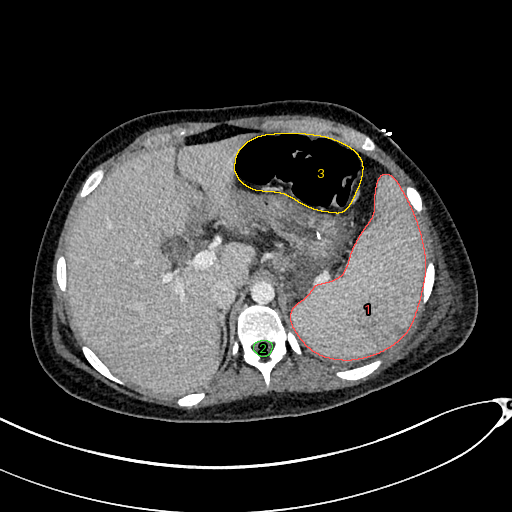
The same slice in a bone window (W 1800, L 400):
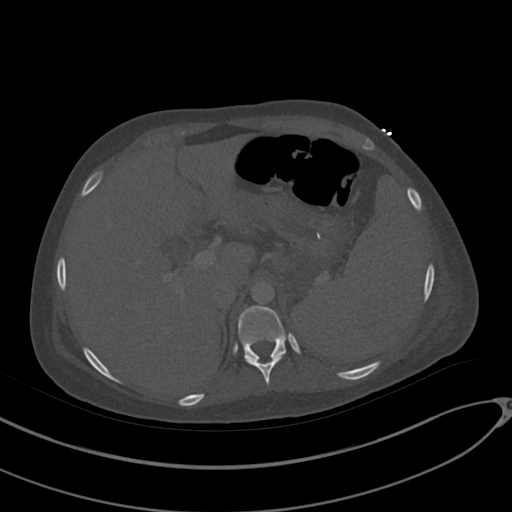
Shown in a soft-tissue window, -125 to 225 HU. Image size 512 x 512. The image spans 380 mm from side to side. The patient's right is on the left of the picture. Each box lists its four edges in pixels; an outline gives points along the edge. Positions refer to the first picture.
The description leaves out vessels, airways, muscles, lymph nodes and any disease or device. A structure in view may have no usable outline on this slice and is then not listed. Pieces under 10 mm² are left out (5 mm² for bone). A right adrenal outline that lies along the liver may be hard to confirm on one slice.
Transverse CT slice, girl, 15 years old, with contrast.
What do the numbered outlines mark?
1: spleen
2: vertebral canal
3: large bowel
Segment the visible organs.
Liver at outline (253, 133) (256, 135) (246, 140) (234, 154) (231, 195) (233, 211) (251, 235) (234, 235) (212, 220) (160, 246) (171, 268) (182, 266) (206, 249) (230, 242) (244, 241) (254, 249) (246, 281) (228, 309) (220, 308) (216, 312) (215, 370) (206, 381) (184, 393) (161, 395) (142, 390) (111, 370) (76, 331) (67, 301) (65, 254) (72, 223) (107, 172) (132, 154) (172, 145) (177, 149) (212, 144). Right adrenal: left=217, top=311, right=226, bottom=363. Stomach: outline (236, 188) (253, 194) (284, 198) (319, 214) (336, 217) (344, 230) (341, 247) (328, 258) (316, 259) (291, 245) (275, 232) (244, 223) (234, 207). Large bowel at outline (274, 133) (325, 136) (349, 146) (358, 154) (363, 166) (362, 176) (351, 203) (344, 211) (336, 213) (313, 209) (283, 193) (252, 189) (238, 179) (234, 171) (238, 150) (257, 136). Vertebral canal: left=253, top=340, right=272, bottom=356. Spleen: outline (382, 174) (391, 175) (399, 184) (421, 234) (425, 276) (417, 310) (407, 332) (383, 351) (351, 360) (324, 357) (299, 338) (292, 327) (290, 313) (315, 285) (331, 281) (343, 273) (356, 240) (372, 217) (375, 187). The bone is at left=56, top=257, right=66, bottom=290; outline (100, 171) (101, 179) (99, 183) (89, 193) (83, 196) (81, 192) (88, 178) (94, 173); outline (84, 347) (92, 351) (108, 369) (109, 372) (121, 382) (120, 383) (110, 379) (100, 373) (88, 361) (84, 354); left=178, top=393, right=204, bottom=406; left=232, top=344, right=237, bottom=353; outline (258, 305) (270, 308) (277, 314) (285, 335) (287, 336) (288, 333) (293, 335) (300, 351) (299, 353) (296, 352) (286, 338) (284, 341) (285, 353) (271, 369) (268, 383) (266, 383) (260, 370) (245, 360) (243, 344) (238, 333) (238, 318) (240, 314) (246, 308) with a hole (264, 336) (274, 341) (275, 346) (270, 354) (271, 360) (266, 363) (260, 363) (258, 361) (259, 356) (251, 349) (250, 345) (258, 339) (262, 339); outline (376, 361) (379, 362) (378, 366) (373, 371) (362, 378) (350, 380) (342, 378) (337, 374) (338, 372) (352, 370); left=362, top=138, right=373, bottom=149; left=406, top=188, right=421, bottom=210; left=424, top=264, right=434, bottom=301. Body surface (skin) at outline (282, 100) (328, 102) (353, 110) (385, 131) (424, 174) (457, 229) (475, 277) (477, 313) (465, 341) (453, 352) (400, 381) (337, 407) (296, 417) (213, 424) (172, 423) (115, 413) (65, 391) (45, 371) (36, 355) (30, 329) (30, 303) (36, 259) (48, 220) (78, 161) (106, 133) (146, 114).